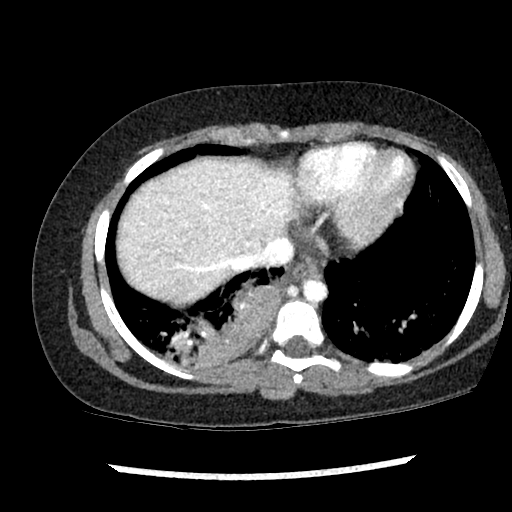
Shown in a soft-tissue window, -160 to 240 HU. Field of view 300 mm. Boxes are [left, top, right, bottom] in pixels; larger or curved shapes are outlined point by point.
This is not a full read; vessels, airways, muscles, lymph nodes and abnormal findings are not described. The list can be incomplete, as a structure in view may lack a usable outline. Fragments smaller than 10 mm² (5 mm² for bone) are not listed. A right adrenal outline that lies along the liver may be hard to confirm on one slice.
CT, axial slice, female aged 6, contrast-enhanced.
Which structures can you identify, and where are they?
| Organ or tissue | Where |
|---|---|
| Right lung | outline 113,226 113,260 123,283 140,296 162,306 170,314 169,316 162,315 160,319 163,322 167,320 175,326 171,330 160,329 153,339 151,337 145,338 144,335 138,336 128,326 116,305 106,264 107,240 110,229; outline 206,144 214,146 226,146 235,149 237,152 201,153 196,151 192,157 184,159 158,173 154,173 146,177 133,188 139,176 147,168 181,150 187,150 189,148 195,148 200,145; [199, 295, 220, 309]; 11.5 cm² |
| Liver | outline 212,155 252,157 279,166 295,181 299,206 285,237 271,241 259,251 234,258 231,261 233,272 228,279 195,301 177,305 144,293 127,280 117,254 118,225 126,204 141,185 185,162; 66.0 cm² |
| Spinal canal | [282, 335, 314, 357] |
| Heart | outline 347,141 366,141 401,150 412,160 415,177 401,215 384,233 355,253 327,254 305,244 294,230 301,193 291,163 298,153 308,148; 38.1 cm² |
| Esophagus | [292, 262, 317, 281]; 1.3 cm² |
| Left lung | outline 419,154 430,158 445,173 465,207 473,239 473,272 469,289 451,326 436,341 423,342 415,354 404,355 398,351 391,357 386,350 378,356 357,349 349,353 332,340 322,322 324,305 330,295 325,270 332,263 340,266 343,260 355,262 361,254 380,243 401,220 422,169 with a hole 413,308 421,319 408,324 404,332 405,342 389,320 393,317 398,319 with a hole 429,311 438,315 431,333 425,315 with a hole 353,319 362,321 370,330 370,340 362,334 359,338 353,334; 59.4 cm² |
| Bones | [94, 211, 109, 260]; outline 102,289 111,299 115,309 125,326 131,334 150,353 175,369 192,376 190,378 184,378 167,372 152,364 141,356 120,335 111,322 101,299; outline 159,149 162,151 153,162 131,180 128,182 125,181 127,173 136,162 147,154; [259, 340, 266, 352]; outline 277,350 279,350 286,357 297,359 311,358 319,355 326,359 337,362 339,364 339,368 336,370 323,364 314,364 305,367 299,371 296,371 280,363 272,361 272,356; [273, 301, 322, 344]; [281, 132, 287, 137]; [293, 374, 302, 383]; [368, 363, 411, 376]; outline 441,158 450,163 466,183 471,200 470,205 464,200 441,164; outline 478,266 480,266 482,269 482,288 477,304 463,329 453,340 448,342 468,298 474,274 |
| Skin surface | outline 325,80 384,84 430,98 470,123 489,153 510,213 510,299 493,349 476,383 456,397 395,413 313,425 215,429 144,423 94,409 77,399 59,380 46,358 32,306 32,265 38,233 52,198 71,168 88,147 118,120 160,98 214,86 |